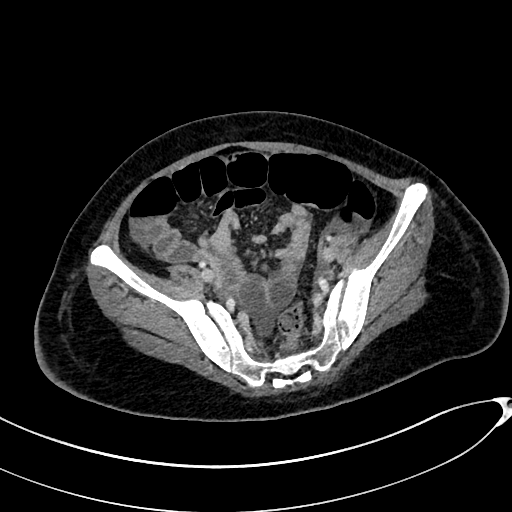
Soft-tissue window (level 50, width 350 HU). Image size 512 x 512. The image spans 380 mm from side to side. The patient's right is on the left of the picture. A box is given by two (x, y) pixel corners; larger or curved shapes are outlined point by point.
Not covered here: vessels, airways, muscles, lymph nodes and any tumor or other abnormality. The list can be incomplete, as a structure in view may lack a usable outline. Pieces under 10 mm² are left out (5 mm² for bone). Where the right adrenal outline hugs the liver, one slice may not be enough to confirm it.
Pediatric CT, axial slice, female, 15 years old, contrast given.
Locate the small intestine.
Outline (242, 150) (259, 150) (265, 154) (265, 183) (273, 195) (271, 200) (256, 207) (240, 207) (237, 211) (239, 228) (229, 233) (230, 241) (249, 274) (267, 278) (281, 262) (273, 253) (276, 248) (286, 247) (291, 230) (288, 227) (272, 235) (270, 231) (282, 214) (289, 212) (293, 204) (312, 213) (295, 295) (279, 311) (248, 312) (238, 308) (233, 297) (219, 296) (214, 291) (216, 275) (207, 262) (161, 261) (139, 248) (129, 235) (131, 228) (146, 228) (167, 219) (193, 244) (209, 236) (222, 219) (220, 215) (209, 216) (216, 197) (204, 196) (187, 205) (179, 203) (169, 173) (207, 155) (225, 155).
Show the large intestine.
At (127, 174)-(176, 227); outline (271, 152) (318, 153) (348, 166) (353, 177) (361, 179) (375, 199) (375, 212) (366, 235) (327, 233) (323, 229) (336, 212) (335, 209) (319, 210) (312, 205) (295, 203) (271, 191) (267, 185) (268, 154); (276, 300)-(304, 350).
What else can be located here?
- Bones: outline (419, 183) (427, 190) (425, 197) (373, 275) (364, 322) (352, 342) (345, 349) (340, 349) (324, 370) (316, 369) (309, 362) (288, 374) (276, 370) (265, 372) (264, 380) (258, 386) (210, 359) (176, 311) (90, 260) (97, 247) (107, 246) (156, 291) (177, 301) (196, 299) (227, 344) (229, 342) (222, 328) (207, 306) (209, 302) (219, 304) (229, 314) (250, 358) (259, 363) (273, 363) (320, 347) (325, 330) (324, 314) (332, 290) (342, 282) (337, 305) (339, 312) (349, 275) (355, 269) (365, 269) (375, 259) (390, 234) (406, 190); (272, 379)-(292, 387); (295, 371)-(311, 382)
- Skin surface: outline (263, 110) (312, 116) (350, 128) (413, 158) (441, 179) (480, 223) (509, 274) (510, 307) (495, 340) (479, 353) (444, 361) (360, 399) (321, 411) (268, 421) (145, 417) (87, 401) (52, 382) (36, 358) (36, 315) (64, 240) (90, 199) (131, 154) (157, 136) (203, 118)